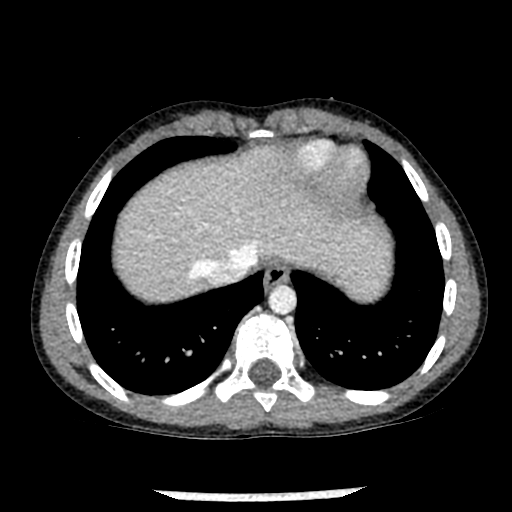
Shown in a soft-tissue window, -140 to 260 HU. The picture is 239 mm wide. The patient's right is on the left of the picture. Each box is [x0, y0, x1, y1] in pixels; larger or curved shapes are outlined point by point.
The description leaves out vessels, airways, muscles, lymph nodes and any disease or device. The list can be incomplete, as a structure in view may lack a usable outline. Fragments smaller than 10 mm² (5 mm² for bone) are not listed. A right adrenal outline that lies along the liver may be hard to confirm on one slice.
CT, axial slice, male, 7 years old, with intravenous contrast.
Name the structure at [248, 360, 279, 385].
Vertebral canal.
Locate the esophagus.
At [263, 263, 288, 293].
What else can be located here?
Right lung: outline 179,136 206,136 232,147 166,165 127,196 115,212 111,226 107,246 111,275 125,295 142,308 167,308 239,284 258,273 263,293 240,317 221,358 206,377 180,391 143,393 118,382 94,356 78,312 78,271 82,246 92,219 112,181 145,150 with a hole 182,346 194,349 194,354 186,360 181,358 with a hole 137,349 142,349 146,356 143,364 139,362 139,356 131,356
Liver: outline 260,143 284,149 290,165 301,176 367,205 383,219 395,241 393,274 386,294 372,304 358,303 333,284 298,267 286,257 265,259 248,273 258,256 252,247 238,246 223,260 196,259 191,264 188,274 191,277 205,276 213,284 212,289 172,302 144,304 112,269 112,244 119,212 144,184 180,162 211,155 239,154
Heart: outline 314,136 331,138 338,145 360,143 365,148 370,163 365,192 373,202 372,205 307,178 292,164 289,155 290,144 300,138
Left lung: outline 367,142 380,148 397,163 419,199 435,235 443,273 443,294 435,337 421,362 396,383 376,389 357,389 325,377 304,352 296,332 298,292 292,276 302,272 316,278 356,308 379,308 392,295 398,275 400,243 388,216 378,208 369,192 372,156
Bone: [65, 240, 80, 283]; [65, 303, 81, 342]; outline 109,170 111,170 111,174 107,187 94,211 87,217 85,215 85,207 88,198 99,181; outline 92,364 99,367 119,385 123,390 127,398 127,401 121,400 112,395 98,382 91,372 90,366; outline 211,376 213,377 203,389 203,393 194,400 178,406 168,405 164,403 163,401 166,398 179,394 205,381; outline 261,314 281,320 292,334 293,368 314,392 307,401 302,401 286,389 273,388 281,377 281,370 268,357 260,357 250,364 247,376 254,385 252,388 242,389 224,402 216,395 216,387 235,369 239,327 251,317; [223, 360, 229, 368]; [250, 130, 272, 137]; [254, 392, 276, 411]; [345, 390, 388, 405]; [403, 160, 427, 200]; [421, 336, 445, 373]; [436, 223, 451, 259]; [443, 279, 456, 314]
Body surface (skin): outline 304,98 347,102 388,122 417,149 461,208 479,247 487,284 485,327 465,367 431,401 398,421 364,431 322,437 196,439 159,435 113,423 71,399 54,383 40,362 32,338 30,312 34,279 45,244 66,202 88,170 125,130 163,108 200,100 257,106